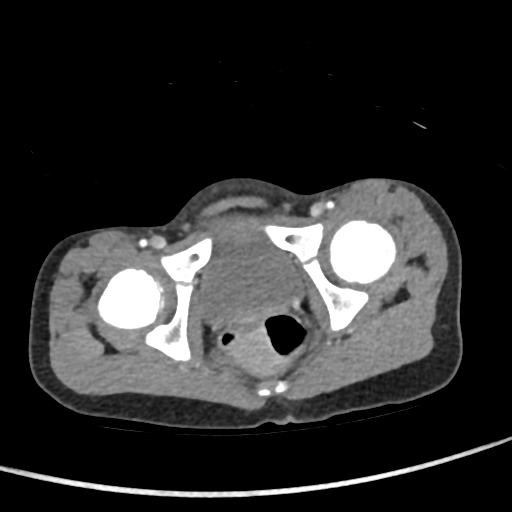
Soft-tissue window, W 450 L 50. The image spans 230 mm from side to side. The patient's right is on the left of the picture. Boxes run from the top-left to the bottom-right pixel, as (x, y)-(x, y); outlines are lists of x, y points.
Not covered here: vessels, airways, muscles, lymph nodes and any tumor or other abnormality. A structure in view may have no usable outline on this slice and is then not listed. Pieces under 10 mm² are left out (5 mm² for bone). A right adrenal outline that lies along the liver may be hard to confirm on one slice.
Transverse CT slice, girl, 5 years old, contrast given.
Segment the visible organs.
[{"structure": "urinary bladder", "location": ["outline (229, 215) (252, 215) (259, 219) (268, 240) (290, 258) (304, 292) (296, 299) (245, 309) (219, 321) (208, 322) (202, 312) (200, 291) (203, 274) (214, 257) (216, 244) (206, 225)"]},
{"structure": "rectum", "location": ["outline (276, 312) (293, 314) (308, 330) (307, 343) (303, 352) (281, 372) (266, 377) (256, 376) (234, 361) (217, 344) (217, 338) (222, 331) (250, 332) (268, 314)"]},
{"structure": "uterus and cervix", "location": ["(230, 310)-(265, 324)"]},
{"structure": "right proximal femur", "location": ["outline (131, 269) (140, 270) (154, 279) (161, 286) (164, 299) (155, 318) (149, 323) (136, 327) (119, 327) (102, 318) (98, 311) (98, 303) (108, 284) (120, 273)"]},
{"structure": "left femoral head", "location": ["outline (356, 221) (380, 226) (390, 236) (394, 245) (394, 259) (390, 267) (376, 278) (366, 282) (351, 281) (339, 275) (333, 267) (330, 256) (335, 235) (344, 226)"]},
{"structure": "other bones", "location": ["outline (207, 238) (211, 241) (209, 258) (194, 273) (190, 282) (192, 289) (186, 324) (190, 356) (187, 360) (175, 360) (146, 343) (146, 336) (149, 332) (159, 325) (168, 324) (173, 319) (178, 299) (176, 285) (189, 284) (173, 279) (162, 265) (161, 259) (183, 251)", "(265, 224)-(322, 262)", "outline (313, 260) (317, 261) (323, 275) (331, 284) (339, 288) (349, 288) (367, 294) (367, 301) (350, 322) (340, 329) (334, 330) (331, 328) (327, 306) (319, 290) (303, 266)"]},
{"structure": "skin surface", "location": ["outline (233, 178) (262, 180) (299, 192) (315, 192) (363, 178) (388, 178) (410, 183) (429, 194) (448, 216) (461, 255) (461, 357) (450, 380) (433, 393) (405, 403) (308, 423) (246, 429) (186, 429) (105, 419) (76, 412) (51, 397) (32, 372) (28, 338) (34, 285) (52, 249) (64, 239) (87, 230) (159, 224) (173, 216) (202, 189)"]}]